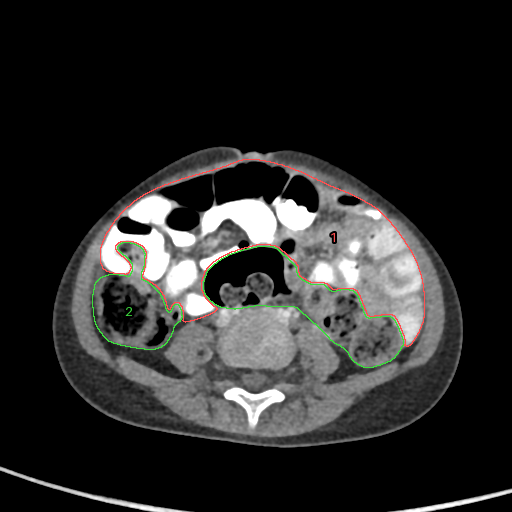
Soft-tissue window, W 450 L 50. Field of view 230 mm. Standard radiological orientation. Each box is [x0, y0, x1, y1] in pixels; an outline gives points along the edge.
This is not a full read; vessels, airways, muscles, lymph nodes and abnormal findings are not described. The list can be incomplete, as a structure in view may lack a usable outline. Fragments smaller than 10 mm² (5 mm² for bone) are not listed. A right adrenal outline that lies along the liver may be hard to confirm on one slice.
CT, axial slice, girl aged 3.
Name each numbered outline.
1: small intestine
2: large intestine
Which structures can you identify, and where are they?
Large intestine: outline 122,242 134,243 143,249 145,255 141,278 160,293 166,309 169,312 174,304 178,304 181,309 180,321 161,347 144,349 113,343 102,335 95,324 92,307 95,282 108,274 128,276 132,270 130,261 117,249; outline 256,246 277,248 295,265 297,274 311,284 324,284 332,291 353,290 367,317 392,317 403,339 395,357 380,365 363,367 293,306 255,305 234,309 220,307 210,301 203,290 207,270 228,254
Small intestine: outline 242,159 270,161 301,171 364,200 391,222 411,250 423,283 423,322 410,345 404,345 404,336 393,315 369,316 356,290 332,289 326,283 306,280 299,275 296,263 274,245 245,247 214,261 204,272 201,289 217,309 185,322 180,304 175,302 168,309 160,290 142,277 146,252 141,245 121,241 115,246 131,266 128,273 113,273 102,268 100,247 104,236 114,220 134,200 164,184
Skeleton: outline 232,388 240,388 252,394 258,394 267,390 277,390 282,394 283,397 281,400 271,403 265,407 260,412 255,423 252,424 248,419 248,414 246,410 239,403 231,399 228,399 225,396 225,393
Outer skin contour: outline 211,147 227,147 252,155 299,151 322,158 384,196 426,236 453,281 462,322 461,350 455,372 441,397 427,412 397,430 375,437 323,445 270,447 131,425 99,411 74,389 58,361 52,331 56,293 73,252 95,222 129,190 171,162